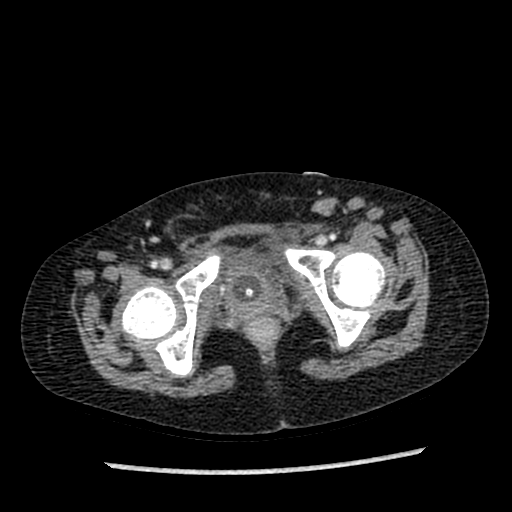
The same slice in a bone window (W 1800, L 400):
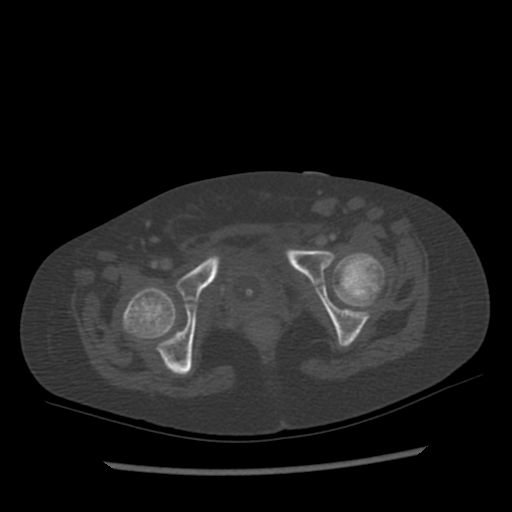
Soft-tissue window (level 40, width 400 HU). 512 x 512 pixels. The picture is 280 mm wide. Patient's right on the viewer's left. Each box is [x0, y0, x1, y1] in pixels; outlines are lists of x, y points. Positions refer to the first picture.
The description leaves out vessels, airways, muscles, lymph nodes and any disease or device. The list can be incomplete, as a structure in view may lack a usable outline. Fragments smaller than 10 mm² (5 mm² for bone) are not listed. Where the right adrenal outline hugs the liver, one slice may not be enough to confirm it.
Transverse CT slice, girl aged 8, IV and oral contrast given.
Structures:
| Structure | Location |
|---|---|
| Urinary bladder | outline 239,268 256,268 263,272 270,291 270,300 265,306 253,310 238,310 234,309 230,305 226,296 226,282 229,275 234,270; 4.9 cm² |
| Rectum | outline 263,313 272,313 277,318 280,326 277,341 273,348 270,350 262,350 256,347 247,337 243,330 244,323 249,318; 3.2 cm² |
| Right femoral head | outline 147,288 156,288 164,292 170,298 174,307 174,319 170,328 162,335 153,338 137,337 126,332 122,327 122,317 126,306 137,293; 6.3 cm² |
| Left femoral head | outline 355,253 365,253 373,256 378,260 385,273 381,294 371,305 366,307 355,306 342,301 337,296 332,282 336,265 344,257; 6.9 cm² |
| Other bones | outline 210,256 218,258 218,268 216,276 200,292 196,303 192,366 188,373 177,374 167,368 156,347 160,342 182,330 186,325 187,315 184,306 186,302 176,287 177,282; outline 289,249 315,249 331,252 335,256 331,263 323,270 323,279 329,300 340,309 368,311 369,317 355,339 347,346 341,346 338,343 334,325 316,293 315,287 305,275 290,264 286,254 |
| Skin surface | outline 251,172 317,172 372,182 423,198 444,211 472,245 487,285 488,321 475,352 431,387 380,409 325,425 262,435 210,435 164,427 65,399 42,385 28,366 21,342 24,303 42,263 69,241 169,190 211,178 |